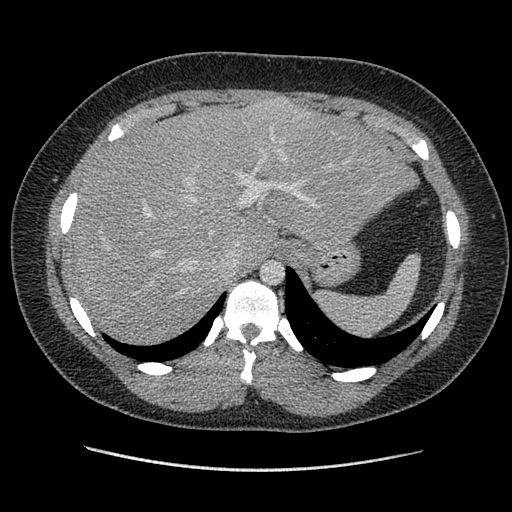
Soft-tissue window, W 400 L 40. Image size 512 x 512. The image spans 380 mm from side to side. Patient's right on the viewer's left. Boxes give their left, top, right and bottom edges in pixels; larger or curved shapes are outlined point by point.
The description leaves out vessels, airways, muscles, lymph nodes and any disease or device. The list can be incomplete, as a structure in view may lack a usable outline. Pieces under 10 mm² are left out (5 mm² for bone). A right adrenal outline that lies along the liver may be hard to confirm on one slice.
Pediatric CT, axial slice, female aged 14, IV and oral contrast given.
Outlined structures:
Spinal canal: left=241, top=324, right=259, bottom=339
Right lung: outline (220, 299) (222, 300) (221, 308) (213, 318) (211, 326) (205, 336) (194, 347) (177, 357) (164, 359) (162, 361) (143, 361) (121, 353) (109, 342) (109, 340) (113, 340) (120, 344) (126, 344) (129, 346) (159, 346) (165, 344) (195, 326); 9.8 cm²
Left lung: outline (288, 268) (298, 277) (321, 313) (350, 336) (376, 340) (402, 332) (422, 319) (425, 322) (421, 330) (399, 352) (385, 361) (353, 367) (333, 365) (313, 355) (301, 343) (290, 324) (286, 314); 26.1 cm²
Esophagus: left=274, top=241, right=310, bottom=264; 3.5 cm²
Liver: outline (282, 96) (303, 108) (358, 121) (409, 167) (420, 183) (385, 205) (344, 241) (319, 246) (293, 235) (287, 236) (260, 265) (227, 285) (196, 321) (169, 339) (132, 345) (100, 333) (78, 296) (70, 257) (76, 203) (94, 168) (127, 137) (170, 116); 288.6 cm²
Spleen: outline (413, 253) (420, 256) (418, 278) (413, 295) (397, 317) (376, 333) (365, 335) (349, 329) (338, 322) (316, 297) (317, 289) (363, 297) (378, 296) (386, 290) (395, 271) (406, 257); 20.4 cm²
Stomach: left=309, top=242, right=360, bottom=286; 9.7 cm²
Bones: outline (73, 193) (77, 197) (74, 214) (70, 226) (64, 232) (62, 231) (60, 225) (61, 210) (66, 200); outline (72, 298) (77, 300) (83, 308) (89, 319) (94, 335) (91, 335) (87, 332) (74, 315) (70, 304) (70, 300); left=109, top=124, right=123, bottom=140; left=138, top=362, right=171, bottom=375; outline (248, 281) (261, 284) (274, 294) (277, 316) (280, 320) (285, 319) (287, 321) (302, 348) (299, 351) (290, 345) (277, 328) (273, 331) (274, 339) (259, 341) (253, 345) (250, 342) (261, 331) (253, 322) (243, 323) (240, 326) (240, 331) (245, 339) (244, 342) (229, 338) (227, 336) (229, 328) (224, 323) (213, 341) (209, 345) (204, 343) (216, 318) (224, 320) (228, 298) (232, 290); outline (243, 350) (246, 350) (249, 353) (253, 352) (255, 355) (255, 358) (251, 366) (251, 379) (249, 382) (240, 376) (245, 365); left=333, top=368, right=374, bottom=382; left=412, top=140, right=428, bottom=159; outline (440, 303) (443, 304) (442, 315) (434, 328) (426, 337) (423, 338) (422, 332) (424, 326) (438, 304); left=446, top=211, right=460, bottom=247
Skin surface: outline (192, 52) (329, 56) (377, 64) (425, 87) (459, 121) (476, 148) (499, 198) (510, 235) (510, 273) (487, 338) (465, 368) (441, 391) (398, 413) (332, 431) (196, 431) (149, 423) (102, 405) (71, 385) (45, 356) (26, 324) (12, 274) (10, 228) (22, 180) (48, 138) (93, 92) (136, 66)